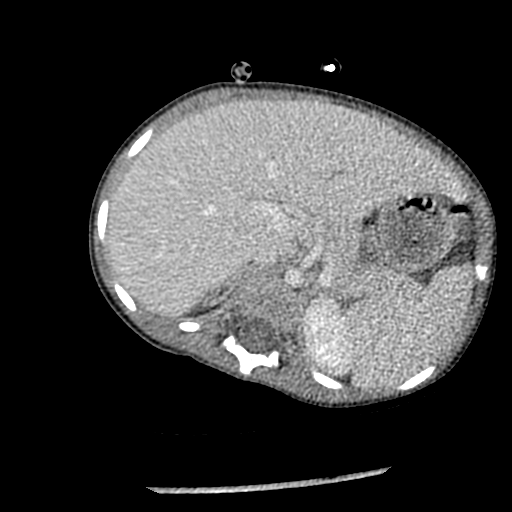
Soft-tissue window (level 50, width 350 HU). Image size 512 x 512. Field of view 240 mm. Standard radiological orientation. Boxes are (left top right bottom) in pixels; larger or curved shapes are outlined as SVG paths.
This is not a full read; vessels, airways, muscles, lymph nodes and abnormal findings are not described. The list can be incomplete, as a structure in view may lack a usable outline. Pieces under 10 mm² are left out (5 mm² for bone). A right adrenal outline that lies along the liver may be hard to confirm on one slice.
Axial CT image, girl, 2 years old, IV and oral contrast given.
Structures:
- Spinal canal: outline M247 318L265 319L273 325L274 341L266 351L251 352L241 345L239 341V329L242 322Z
- Liver: outline M245 100L316 102L374 116L398 129L440 162L463 184L466 197L462 200L429 190L394 194L372 206L347 230L318 249L256 261L237 269L207 286L192 304L178 313L165 314L149 309L130 294L110 261L108 227L116 196L137 158L170 128L208 108Z
- Spleen: outline M457 265H467L473 270V288L465 318L447 346L428 364L400 381L381 386L355 384L352 377L356 349L348 310L424 289L438 271Z
- Left kidney: outline M325 292L331 295L341 308L351 335L353 368L340 376L325 373L317 366L308 350L304 335L306 311L316 296Z
- Bones: (97 201 108 238); (115 285 135 310); (128 130 151 155); (180 321 198 331); outline M230 336L234 339V343L236 345H239L250 354H261L268 357L273 352H276L278 355L277 363L275 365L272 364L270 366L260 364L253 367L249 373H243L240 370V363L238 358L235 354L229 351L224 344V341Z; (314 373 340 388); (400 367 433 389); (476 265 486 279)
- Skin surface: outline M242 78L328 88L387 108L439 138L467 164L480 182L491 205L496 227L493 285L469 345L456 364L436 382L410 395L372 405L347 408L312 405L159 349L134 332L105 299L92 271L88 228L94 195L111 158L144 120L170 101L218 80Z